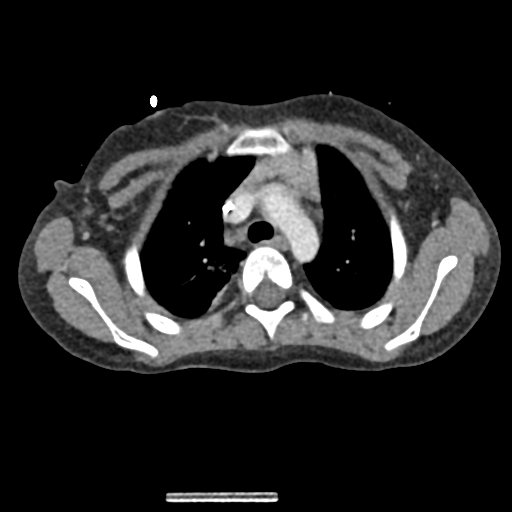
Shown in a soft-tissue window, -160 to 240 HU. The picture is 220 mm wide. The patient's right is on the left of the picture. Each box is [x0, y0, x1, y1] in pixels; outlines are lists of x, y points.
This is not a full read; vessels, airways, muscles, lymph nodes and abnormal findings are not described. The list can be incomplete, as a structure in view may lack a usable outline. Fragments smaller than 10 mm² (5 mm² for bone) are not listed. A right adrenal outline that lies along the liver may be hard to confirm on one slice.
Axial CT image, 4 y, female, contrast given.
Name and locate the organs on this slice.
Right lung: outline 242,156 250,157 253,162 224,199 221,220 223,243 242,252 243,256 204,312 195,317 177,315 160,304 146,285 142,271 145,243 176,178 186,167 198,160 213,163 223,157; about 20.4 cm² on this slice
Thymus: outline 294,151 300,154 315,180 319,194 318,201 304,195 277,178 248,187 234,195 256,165 259,158 278,157; about 3.7 cm² on this slice
Spinal canal: [255, 280, 283, 308]
Esophagus: [261, 234, 289, 250]
Left lung: outline 323,148 335,151 355,171 381,219 391,248 391,270 387,282 381,294 362,307 335,305 316,289 306,271 306,267 318,259 326,242 320,174 320,151; about 15.4 cm² on this slice
Skeleton: outline 71,278 79,278 85,280 91,286 100,308 110,321 126,335 152,346 157,351 156,355 153,356 144,351 126,347 119,344 114,339 114,336 109,326 92,303 69,284 69,280; [126, 249, 142, 294]; [146, 313, 179, 334]; [228, 130, 287, 153]; [243, 248, 291, 292]; outline 289,301 292,303 293,307 282,316 275,326 273,334 271,336 264,325 257,318 246,311 247,306 253,305 260,310 271,312 276,310 283,303; [302, 292, 333, 322]; [361, 304, 391, 328]; outline 451,255 456,257 456,264 442,278 435,295 421,321 417,336 391,349 387,349 385,345 389,341 405,332 420,316 434,288 440,262 444,258; outline 392,220 397,225 405,245 405,265 403,268 403,272 398,278 395,274 395,260 391,229
Outer skin contour: outline 308,94 348,96 401,122 461,173 487,211 497,233 501,254 497,281 479,318 452,347 423,363 375,371 299,363 257,373 220,369 134,373 101,367 73,355 36,322 24,302 18,281 18,266 26,239 54,193 56,183 78,180 92,155 115,130 185,102 221,100 260,104